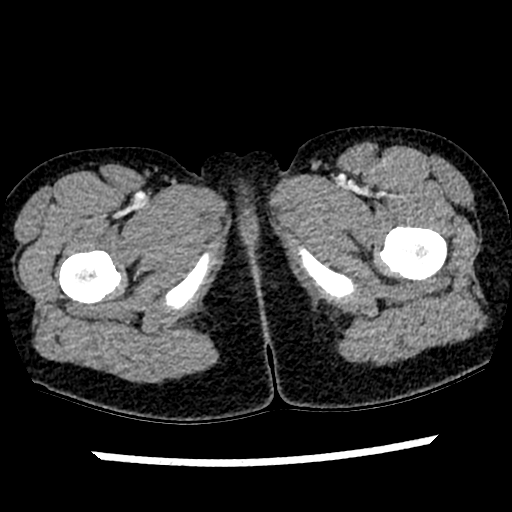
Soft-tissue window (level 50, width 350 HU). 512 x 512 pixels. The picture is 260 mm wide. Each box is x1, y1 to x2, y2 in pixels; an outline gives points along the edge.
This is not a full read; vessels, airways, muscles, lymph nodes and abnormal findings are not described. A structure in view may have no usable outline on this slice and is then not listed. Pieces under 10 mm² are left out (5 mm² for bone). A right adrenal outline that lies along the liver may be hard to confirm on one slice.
Pediatric CT, axial slice, 10 y, female, with intravenous contrast.
Outlined structures:
Right proximal femur: x1=61 y1=251 x2=119 y2=302; 6.0 cm²
Left proximal femur: outline [395, 228, 426, 228, 436, 232, 442, 238, 446, 248, 441, 266, 432, 274, 422, 278, 406, 277, 392, 268, 382, 257, 382, 252, 386, 247, 387, 235]; 6.8 cm²
Other bones: outline [205, 254, 207, 254, 208, 256, 207, 268, 201, 282, 193, 295, 182, 306, 178, 308, 168, 305, 166, 303, 166, 295, 168, 292, 186, 278]; outline [302, 249, 307, 251, 328, 269, 343, 275, 350, 280, 353, 290, 348, 294, 340, 297, 331, 295, 327, 292, 317, 283, 304, 266, 302, 255, 300, 253]
Skin surface: outline [363, 125, 417, 128, 447, 138, 486, 172, 510, 212, 510, 300, 491, 353, 477, 372, 437, 391, 382, 407, 319, 412, 276, 403, 248, 417, 202, 424, 158, 423, 99, 411, 58, 397, 33, 378, 19, 351, 1, 300, 0, 271, 1, 211, 14, 187, 31, 170, 67, 152, 113, 146, 154, 149, 188, 166, 195, 166, 221, 152, 262, 151, 286, 159, 320, 134]